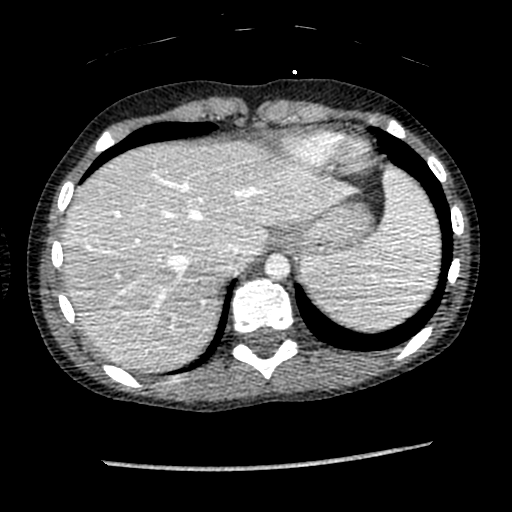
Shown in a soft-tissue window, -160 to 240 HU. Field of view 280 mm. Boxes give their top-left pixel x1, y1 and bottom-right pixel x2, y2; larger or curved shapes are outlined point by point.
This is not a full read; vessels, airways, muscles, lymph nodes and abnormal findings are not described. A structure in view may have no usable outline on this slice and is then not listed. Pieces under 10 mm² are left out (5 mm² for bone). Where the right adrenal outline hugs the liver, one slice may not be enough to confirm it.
Transverse CT slice, 10-year-old boy, with intravenous contrast.
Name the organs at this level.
Spinal canal, right lung, left lung, heart, liver, spleen and stomach.
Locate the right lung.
Outline [163, 122, 184, 122, 192, 124, 205, 122, 213, 125, 213, 128, 203, 133, 163, 139, 160, 141, 150, 141, 130, 147, 107, 159, 93, 170, 90, 170, 91, 166, 100, 155, 118, 144, 133, 132, 145, 126, 160, 124]; outline [223, 314, 225, 315, 225, 317, 222, 333, 213, 350, 205, 358, 201, 360, 201, 358, 207, 352, 216, 336]; 5.6 cm².
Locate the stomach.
Outline [351, 202, 365, 204, 373, 216, 372, 230, 361, 238, 338, 247, 316, 250, 281, 253, 270, 247, 270, 234, 276, 226, 311, 222, 333, 208]; 10.0 cm².
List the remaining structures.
Spinal canal: outline [265, 328, 271, 329, 277, 333, 279, 338, 279, 345, 276, 350, 271, 353, 257, 354, 252, 351, 249, 347, 248, 336, 257, 330]
Left lung: outline [378, 129, 406, 144, 439, 182, 449, 209, 451, 260, 439, 302, 417, 331, 405, 340, 381, 349, 349, 349, 323, 341, 310, 330, 296, 300, 298, 287, 309, 302, 336, 325, 357, 334, 382, 334, 406, 323, 429, 303, 442, 273, 443, 235, 436, 208, 422, 184, 395, 164, 382, 150, 376, 134]; 15.7 cm²
Heart: outline [320, 125, 361, 128, 373, 144, 375, 157, 371, 168, 353, 176, 322, 173, 288, 159, 272, 143, 271, 139, 275, 135]; 12.2 cm²
Liver: outline [184, 139, 251, 141, 295, 167, 354, 186, 358, 191, 306, 222, 277, 224, 269, 229, 260, 261, 224, 286, 215, 330, 197, 357, 185, 365, 160, 373, 133, 371, 116, 364, 96, 349, 72, 307, 63, 262, 64, 221, 81, 183, 106, 162, 132, 148]; 123.7 cm²
Spleen: outline [389, 162, 408, 173, 426, 194, 439, 223, 441, 260, 435, 285, 414, 314, 390, 329, 366, 333, 348, 328, 325, 315, 299, 282, 294, 261, 300, 252, 345, 248, 377, 228, 385, 207, 381, 175]; 41.7 cm²
Bones: x1=51 y1=241 x2=62 y2=266; x1=57 y1=182 x2=73 y2=210; x1=59 y1=295 x2=74 y2=322; x1=96 y1=132 x2=114 y2=151; outline [104, 366, 115, 366, 117, 368, 122, 369, 134, 379, 138, 386, 127, 386, 121, 382, 116, 381, 105, 371]; outline [264, 279, 272, 284, 279, 285, 287, 294, 292, 321, 287, 327, 281, 329, 264, 323, 251, 331, 239, 331, 235, 328, 237, 322, 233, 310, 236, 292, 248, 282]; outline [287, 340, 290, 340, 295, 343, 296, 352, 291, 357, 279, 363, 273, 369, 268, 378, 266, 378, 259, 370, 252, 365, 239, 360, 233, 354, 234, 348, 241, 344, 246, 346, 258, 358, 269, 359]; x1=387 y1=120 x2=404 y2=137; outline [428, 327, 431, 328, 431, 332, 427, 339, 415, 351, 398, 359, 398, 356, 413, 337, 423, 329]; x1=428 y1=156 x2=446 y2=181; x1=448 y1=258 x2=459 y2=283; x1=451 y1=206 x2=463 y2=234
Skin surface: x1=1 y1=242 x2=11 y2=280; outline [285, 78, 339, 80, 378, 92, 408, 111, 453, 159, 473, 200, 480, 241, 475, 291, 458, 335, 439, 354, 397, 377, 360, 391, 317, 401, 264, 403, 204, 413, 119, 401, 95, 393, 75, 381, 57, 364, 40, 335, 24, 276, 24, 255, 32, 218, 54, 168, 100, 112, 136, 92, 191, 80, 260, 84]